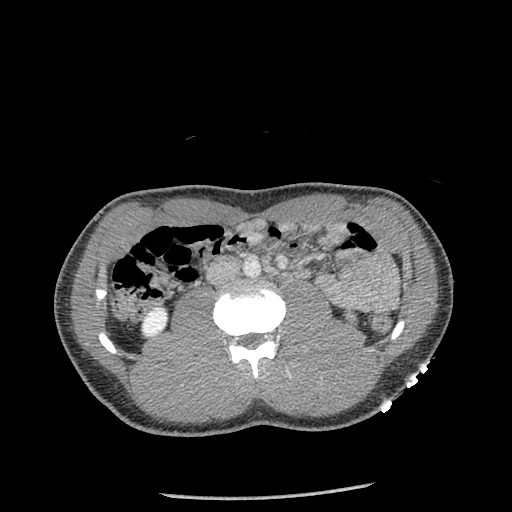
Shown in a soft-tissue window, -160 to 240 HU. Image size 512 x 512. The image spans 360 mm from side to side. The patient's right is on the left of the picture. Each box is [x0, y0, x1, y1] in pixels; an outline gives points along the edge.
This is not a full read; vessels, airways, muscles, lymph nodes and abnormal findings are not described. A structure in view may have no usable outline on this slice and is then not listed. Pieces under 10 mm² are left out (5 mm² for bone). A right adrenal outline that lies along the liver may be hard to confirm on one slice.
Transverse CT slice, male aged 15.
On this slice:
[{"structure": "large intestine", "location": ["outline 137,243 148,250 157,260 166,281 167,295 161,304 151,307 137,323 130,324 117,320 111,312 110,278 114,264", "[333, 220, 378, 258]", "[371, 315, 392, 336]"], "area": "24.0 cm²"},
{"structure": "small intestine", "location": ["outline 255,218 280,222 338,220 345,231 328,248 316,247 297,257 245,249 228,257 213,259 203,267 197,282 182,287 171,284 157,256 140,241 144,234 158,226 188,223 231,225", "[282, 268, 313, 280]", "outline 379,249 391,256 400,277 400,299 394,309 372,313 354,307 340,306 330,300 316,285 315,279 319,274 335,274 356,259"], "area": "56.6 cm²"},
{"structure": "right kidney", "location": ["[141, 307, 167, 337]"], "area": "3.1 cm²"},
{"structure": "spinal canal", "location": ["[238, 334, 262, 348]"]},
{"structure": "duodenum", "location": ["[266, 266, 279, 275]"]},
{"structure": "left kidney", "location": ["[345, 312, 357, 323]"]},
{"structure": "bones", "location": ["[96, 290, 105, 297]", "[100, 334, 114, 351]", "[213, 290, 285, 335]", "outline 268,341 271,341 275,344 274,355 271,358 262,357 259,359 257,363 256,376 253,374 252,367 246,359 244,358 237,362 234,362 232,360 230,353 230,347 232,345 241,346 246,349 252,350", "[392, 322, 403, 337]"]},
{"structure": "skin surface", "location": ["outline 301,182 372,186 392,191 407,200 434,231 451,268 453,303 444,334 423,371 384,410 357,423 325,431 256,425 217,435 176,437 139,430 117,417 94,396 78,374 64,348 54,316 58,275 85,226 107,203 138,190 188,184 258,190"]}]